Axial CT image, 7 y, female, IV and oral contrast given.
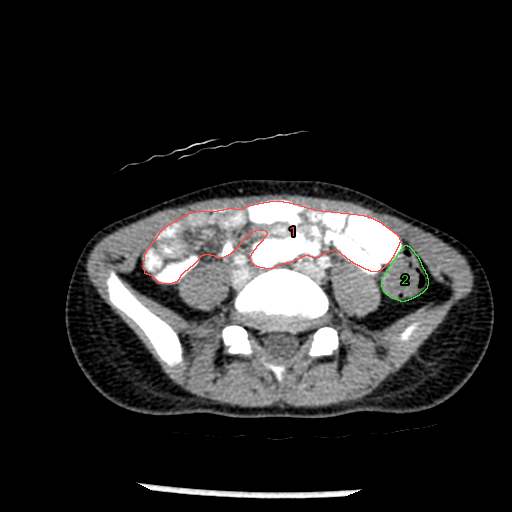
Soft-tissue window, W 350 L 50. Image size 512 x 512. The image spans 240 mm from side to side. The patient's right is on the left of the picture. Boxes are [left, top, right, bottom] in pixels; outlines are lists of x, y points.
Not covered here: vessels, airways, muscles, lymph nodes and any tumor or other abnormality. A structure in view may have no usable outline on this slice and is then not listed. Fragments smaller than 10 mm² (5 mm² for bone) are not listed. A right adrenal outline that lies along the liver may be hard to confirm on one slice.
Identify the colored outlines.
1: small intestine
2: large intestine
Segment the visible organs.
- Small intestine: outline 269,201 368,216 396,233 400,242 391,260 378,271 365,269 335,250 319,257 305,255 273,268 264,268 250,260 251,253 267,233 256,230 224,257 202,255 175,282 159,283 144,273 143,260 148,247 165,226 183,215 196,211 242,209
- Large intestine: outline 404,245 409,246 418,256 427,274 428,285 419,295 405,301 400,301 390,297 383,291 381,280 384,273
- Bones: outline 112,273 145,308 166,323 175,333 181,351 180,360 178,362 169,364 162,359 145,332 132,318 111,301 107,282; outline 232,325 240,326 245,330 250,345 249,353 232,353 229,351 230,346 224,342 222,333 226,327; outline 279,269 295,271 313,281 327,299 328,304 325,312 317,317 308,317 299,313 287,316 266,314 261,310 239,311 235,305 236,299 240,292 248,286 248,281 261,272; outline 323,327 329,327 336,332 337,346 329,354 313,356 309,352 312,346 312,342 314,340 313,337 315,333 320,328; [402, 326, 414, 339]
- Skin surface: outline 244,179 311,180 345,186 425,222 467,247 485,273 493,301 489,343 467,382 443,403 416,413 354,413 317,419 233,418 207,414 154,416 124,409 100,394 74,357 65,323 67,291 84,247 100,230 126,216 188,192